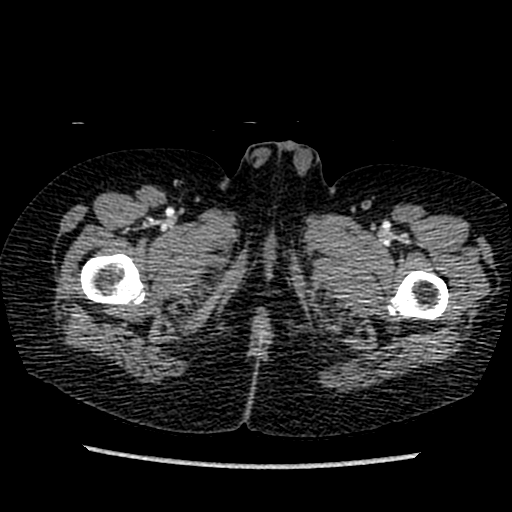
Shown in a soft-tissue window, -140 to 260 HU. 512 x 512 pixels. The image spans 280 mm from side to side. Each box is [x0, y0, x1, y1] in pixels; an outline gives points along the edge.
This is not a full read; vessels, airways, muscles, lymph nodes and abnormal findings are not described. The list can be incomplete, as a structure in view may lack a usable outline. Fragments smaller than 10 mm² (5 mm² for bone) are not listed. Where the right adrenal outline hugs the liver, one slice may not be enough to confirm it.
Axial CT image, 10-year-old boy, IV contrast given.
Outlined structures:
[{"structure": "gonads (testes)", "location": ["[250, 147, 270, 168]", "[292, 148, 312, 176]"]},
{"structure": "bones", "location": ["outline 114,254 123,254 131,258 138,271 139,280 143,285 139,291 141,293 144,292 144,298 138,304 134,303 133,299 123,304 95,301 90,299 82,289 80,278 86,263 91,258", "[388, 270, 449, 319]"]},
{"structure": "skin surface", "location": ["outline 269,141 292,141 309,147 331,177 372,164 422,166 469,178 502,201 510,213 510,298 489,359 471,392 454,405 412,421 361,435 297,441 276,439 249,430 206,437 159,433 93,411 37,380 26,367 16,344 1,298 0,271 1,241 35,195 68,168 108,152 179,148 201,153 231,168 252,146"]}]